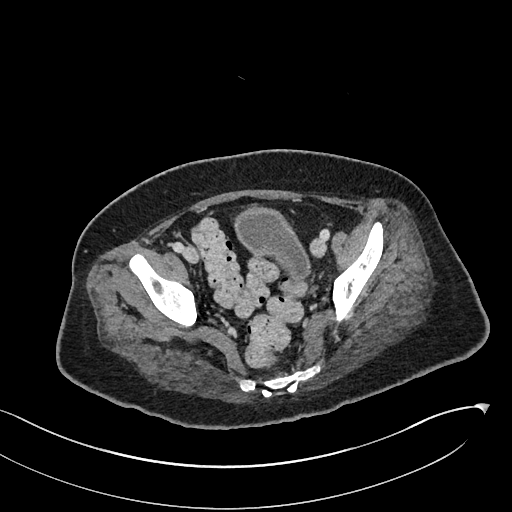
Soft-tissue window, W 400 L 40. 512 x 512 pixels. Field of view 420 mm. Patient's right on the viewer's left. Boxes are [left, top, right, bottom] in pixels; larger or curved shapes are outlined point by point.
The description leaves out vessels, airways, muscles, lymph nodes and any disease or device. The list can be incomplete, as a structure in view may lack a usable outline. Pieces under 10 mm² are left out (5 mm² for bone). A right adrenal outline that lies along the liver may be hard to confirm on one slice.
CT, axial slice, 15 y, boy, contrast given.
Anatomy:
Large intestine at outline 207,216 218,221 219,228 231,241 245,282 247,261 256,255 276,263 291,279 307,284 308,290 301,302 303,315 299,321 287,326 291,339 279,353 271,347 248,342 245,320 214,299 214,288 206,280 204,263 191,239 191,228. Urinary bladder: outline 253,206 264,206 283,215 309,260 309,273 304,279 292,278 276,260 265,254 252,253 239,240 234,231 234,220 239,213. Rectum at [244, 345, 278, 369]. The bones are at outline 136,254 141,255 160,277 181,284 193,294 196,318 191,325 186,326 174,321 155,306 139,278 129,265 129,261; [240, 380, 254, 391]; [262, 390, 271, 396]; outline 318,365 318,371 305,379 293,379 281,387 271,387 265,384 265,382 267,381 291,376 296,372 306,373 308,369; [288, 382, 297, 392]; outline 377,222 379,222 382,227 383,243 380,258 346,315 338,320 333,300 334,281 359,257 365,247 372,227. Skin surface at outline 269,149 336,154 383,166 410,180 431,204 471,278 489,324 483,344 460,361 327,413 261,427 198,429 177,425 113,403 67,378 56,360 56,344 72,284 74,251 88,223 118,196 165,170 197,160.